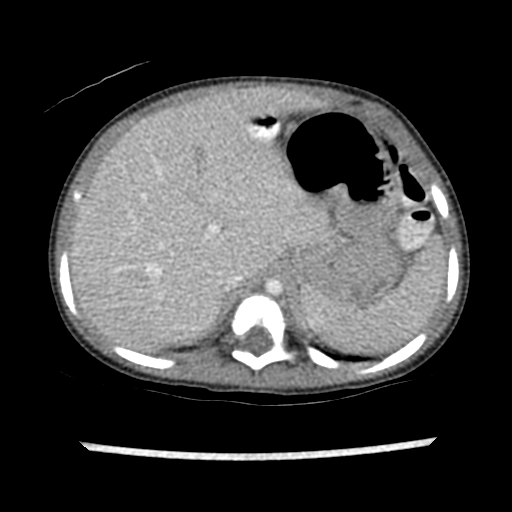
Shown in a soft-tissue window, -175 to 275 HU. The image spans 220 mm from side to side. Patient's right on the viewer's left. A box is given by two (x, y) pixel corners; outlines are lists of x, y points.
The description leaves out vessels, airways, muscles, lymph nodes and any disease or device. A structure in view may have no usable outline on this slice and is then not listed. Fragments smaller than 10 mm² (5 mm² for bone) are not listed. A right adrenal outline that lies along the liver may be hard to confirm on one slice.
Pediatric CT, axial slice, girl under 2 years old, with intravenous and oral contrast.
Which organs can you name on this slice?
Liver, spinal canal, small intestine, stomach, spleen, pancreas and large intestine.
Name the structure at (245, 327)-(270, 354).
Spinal canal.
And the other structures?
Liver: outline (242, 90) (313, 94) (328, 105) (327, 111) (260, 115) (253, 119) (252, 130) (258, 138) (277, 146) (301, 190) (327, 214) (329, 231) (314, 243) (288, 250) (261, 267) (235, 275) (228, 284) (223, 308) (203, 332) (188, 339) (161, 344) (131, 346) (121, 343) (90, 319) (77, 292) (74, 231) (94, 175) (111, 150) (149, 116) (185, 103)
Small intestine: (253, 116)-(287, 137); outline (387, 141) (390, 141) (396, 147) (403, 159) (411, 167) (424, 185) (428, 193) (428, 199) (425, 203) (416, 206) (409, 206) (404, 202) (400, 190) (398, 177) (394, 170) (394, 161) (385, 143)
Stomach: outline (330, 110) (348, 113) (374, 131) (403, 196) (404, 212) (392, 233) (400, 263) (399, 281) (384, 297) (359, 306) (351, 305) (315, 285) (300, 271) (335, 256) (342, 249) (334, 215) (304, 192) (286, 161) (286, 147) (297, 126)
Spleen: outline (434, 233) (439, 235) (443, 248) (441, 289) (431, 313) (407, 341) (388, 351) (360, 355) (338, 349) (309, 330) (298, 300) (300, 287) (316, 286) (353, 306) (374, 303) (396, 287)
Pancreas: (301, 233)-(337, 263)
Large intestine: (393, 208)-(435, 249)
Skeleton: (59, 254)-(75, 312); outline (118, 347) (123, 347) (125, 349) (153, 358) (169, 360) (172, 362) (172, 364) (169, 367) (164, 368) (144, 366) (121, 356) (116, 351) (116, 348); outline (254, 295) (266, 296) (278, 306) (284, 323) (282, 339) (279, 345) (291, 356) (290, 358) (271, 361) (257, 369) (240, 361) (232, 354) (236, 350) (248, 352) (255, 357) (259, 357) (276, 346) (270, 332) (261, 321) (251, 326) (242, 334) (237, 334) (233, 329) (232, 323) (239, 306) (246, 298); (309, 349)-(336, 367); outline (422, 334) (425, 337) (421, 345) (405, 359) (383, 369) (379, 369) (372, 372) (363, 372) (363, 370) (366, 370) (381, 363) (393, 353) (395, 353) (413, 339); (431, 185)-(448, 216); (447, 248)-(458, 300)
Outer skin contour: outline (220, 76) (293, 76) (360, 88) (392, 104) (415, 127) (439, 161) (463, 216) (469, 248) (469, 281) (463, 308) (453, 330) (445, 342) (410, 373) (375, 387) (303, 397) (218, 393) (160, 385) (125, 375) (91, 355) (66, 327) (50, 283) (48, 242) (58, 197) (76, 159) (92, 137) (131, 104) (177, 84)